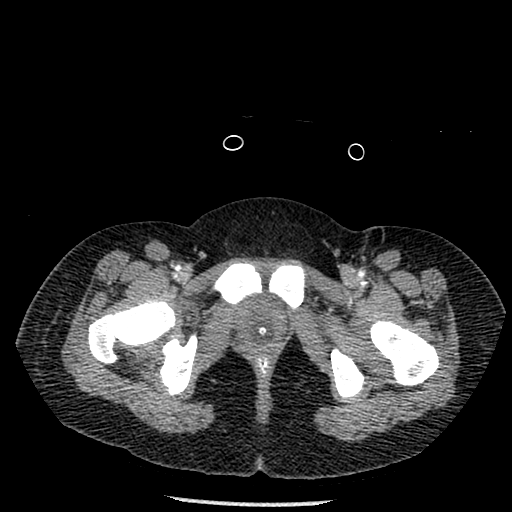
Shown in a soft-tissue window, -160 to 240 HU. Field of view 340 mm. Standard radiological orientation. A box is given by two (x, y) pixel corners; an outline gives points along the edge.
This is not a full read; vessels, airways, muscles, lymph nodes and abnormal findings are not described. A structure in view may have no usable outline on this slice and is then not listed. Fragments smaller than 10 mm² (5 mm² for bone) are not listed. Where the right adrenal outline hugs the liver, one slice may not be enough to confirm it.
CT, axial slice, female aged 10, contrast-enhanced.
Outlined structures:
[{"structure": "right proximal femur", "location": ["outline (146, 302) (162, 302) (170, 308) (174, 318) (170, 327) (155, 339) (142, 343) (129, 344) (117, 338) (112, 344) (116, 360) (112, 363) (106, 363) (98, 359) (90, 348) (90, 326) (109, 314) (123, 312)"]},
{"structure": "urinary bladder", "location": ["outline (253, 298) (267, 298) (276, 302) (284, 310) (287, 318) (287, 327) (282, 340) (269, 349) (254, 349) (246, 346) (239, 339) (236, 332) (238, 309) (245, 301)"]},
{"structure": "rectum", "location": ["outline (262, 354) (269, 355) (271, 357) (269, 370) (265, 378) (262, 378) (260, 376) (255, 366) (256, 357)"]},
{"structure": "left proximal femur", "location": ["outline (380, 321) (398, 326) (433, 347) (438, 365) (424, 380) (412, 385) (403, 385) (396, 381) (393, 362) (374, 344) (370, 336) (372, 326)"]},
{"structure": "other bones", "location": ["outline (193, 336) (197, 340) (197, 345) (192, 362) (189, 381) (182, 391) (179, 393) (170, 394) (162, 381) (160, 373) (165, 360) (163, 347) (167, 342) (174, 338) (181, 346) (184, 346)", "outline (236, 263) (250, 264) (254, 267) (254, 269) (259, 274) (261, 280) (261, 290) (246, 294) (235, 303) (230, 303) (224, 299) (221, 292) (216, 287) (216, 282) (227, 268)", "outline (283, 265) (299, 266) (303, 271) (303, 298) (301, 303) (296, 307) (291, 306) (280, 295) (271, 291) (269, 288) (272, 274) (280, 266)", "outline (334, 350) (337, 350) (348, 357) (363, 376) (364, 382) (361, 386) (361, 389) (352, 396) (341, 396) (335, 386) (336, 383) (334, 380) (330, 356)"]},
{"structure": "skin surface", "location": ["outline (255, 197) (300, 202) (357, 230) (403, 226) (432, 232) (463, 251) (494, 287) (503, 307) (503, 318) (487, 363) (451, 420) (411, 457) (356, 475) (295, 481) (261, 474) (233, 477) (168, 469) (71, 429) (40, 393) (20, 354) (18, 331) (39, 287) (74, 246) (95, 232) (118, 224) (144, 221) (187, 224) (230, 202)"]}]